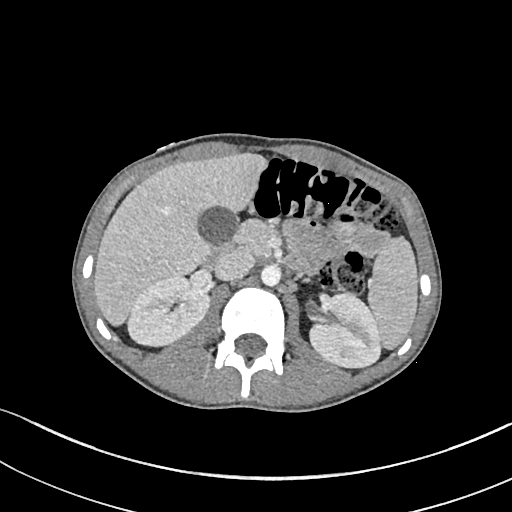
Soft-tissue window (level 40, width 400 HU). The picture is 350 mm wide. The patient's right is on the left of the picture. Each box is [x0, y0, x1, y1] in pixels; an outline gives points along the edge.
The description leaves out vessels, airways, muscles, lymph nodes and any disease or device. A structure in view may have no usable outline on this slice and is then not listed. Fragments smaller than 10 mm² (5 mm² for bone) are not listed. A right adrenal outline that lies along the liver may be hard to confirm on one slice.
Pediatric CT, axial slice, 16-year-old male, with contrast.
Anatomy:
| Organ or tissue | Where |
|---|---|
| Spinal canal | [236, 333, 265, 356] |
| Liver | outline 245,153 265,159 246,205 239,210 222,203 203,206 193,220 196,236 208,248 200,262 187,273 161,277 144,285 133,298 123,322 111,324 98,305 94,280 102,235 122,201 148,177 173,164; 65.5 cm² |
| Gallbladder | [195, 204, 239, 247]; 7.0 cm² |
| Spleen | outline 395,237 405,239 413,253 417,273 417,303 413,322 406,337 396,347 387,349 382,342 378,324 368,301 368,293 375,260 383,246; 19.4 cm² |
| Pancreas | [238, 217, 279, 255]; 5.1 cm² |
| Duodenum | outline 234,239 237,239 240,245 218,258 212,270 201,267 201,263 212,249 228,244; 2.2 cm² |
| Small intestine | outline 342,211 353,215 367,228 389,233 391,237 371,259 359,249 348,248 338,261 330,257 323,260 313,275 300,276 293,273 283,261 285,242 281,230 282,220 315,220 324,228; 19.2 cm² |
| Large intestine | outline 271,156 300,159 350,178 361,178 397,207 400,230 373,229 345,209 341,209 324,226 313,218 263,218 251,212 250,200 256,191 259,175; [317, 250, 370, 295]; 41.4 cm² |
| Right kidney | outline 176,276 186,278 209,296 209,307 205,315 187,333 167,345 151,346 134,341 128,333 127,319 136,296 145,286; 20.0 cm² |
| Left kidney | outline 339,293 349,294 363,302 375,321 380,340 380,354 377,360 368,366 359,368 339,366 320,355 310,343 309,331 315,323 339,322 329,309 330,299; 17.7 cm² |
| Bones | [83, 256, 92, 277]; [97, 319, 110, 339]; outline 244,288 257,288 274,295 281,306 284,328 282,372 278,374 274,369 255,371 250,376 250,387 246,397 241,394 240,371 224,364 219,368 215,366 218,346 226,333 222,328 224,309 231,298 with a hole 247,332 257,333 267,342 265,354 257,358 248,369 244,365 243,358 234,351 233,343 240,334; [398, 339, 410, 354]; [420, 275, 430, 295] |
| Skin surface | outline 221,133 304,138 332,144 396,176 413,191 425,214 437,253 441,299 425,344 395,376 356,397 310,411 270,411 253,407 204,409 183,405 154,393 115,366 93,344 80,319 72,284 78,239 92,205 106,185 133,162 174,142 |